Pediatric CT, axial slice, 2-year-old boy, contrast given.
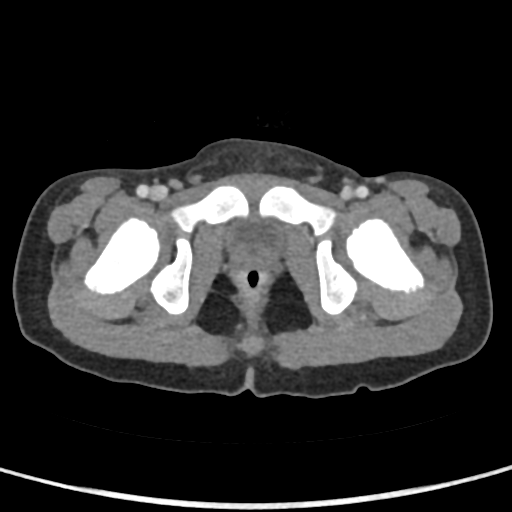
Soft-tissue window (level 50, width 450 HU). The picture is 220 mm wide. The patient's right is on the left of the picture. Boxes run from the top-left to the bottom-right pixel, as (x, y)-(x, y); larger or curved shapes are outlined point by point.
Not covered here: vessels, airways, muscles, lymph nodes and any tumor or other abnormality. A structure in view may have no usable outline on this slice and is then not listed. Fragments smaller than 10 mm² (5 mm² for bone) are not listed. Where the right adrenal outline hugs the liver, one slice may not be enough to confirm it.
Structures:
The urinary bladder is at outline (237, 218) (272, 218) (276, 220) (282, 231) (283, 245) (281, 251) (262, 259) (245, 259) (238, 257) (227, 241) (229, 225). Rectum: outline (256, 269) (266, 271) (267, 280) (265, 289) (261, 297) (257, 301) (250, 301) (243, 295) (238, 284) (237, 278) (239, 274) (242, 272). Prostate: (241, 260)-(266, 269). The right proximal femur is at outline (131, 218) (140, 218) (157, 234) (159, 252) (155, 264) (144, 276) (117, 295) (92, 291) (85, 281) (89, 268) (118, 225). Left proximal femur: outline (370, 217) (380, 218) (392, 228) (403, 250) (423, 276) (424, 287) (421, 290) (409, 295) (394, 292) (370, 281) (355, 270) (346, 255) (346, 237) (359, 223). The other bones are at outline (180, 238) (183, 238) (188, 242) (191, 251) (191, 266) (188, 278) (188, 305) (181, 313) (172, 314) (156, 301) (150, 289) (155, 277) (176, 259) (178, 251) (176, 242); outline (220, 186) (232, 186) (237, 188) (243, 194) (247, 201) (247, 214) (234, 215) (225, 221) (218, 223) (209, 223) (204, 219) (199, 219) (192, 226) (190, 231) (182, 229) (174, 218) (173, 212) (179, 208) (199, 202); outline (276, 186) (291, 188) (308, 202) (333, 212) (334, 216) (330, 226) (323, 233) (316, 235) (313, 226) (308, 221) (294, 224) (274, 215) (262, 215) (260, 213) (260, 201) (269, 190); outline (323, 240) (330, 241) (330, 251) (333, 260) (339, 264) (356, 283) (356, 290) (352, 300) (337, 314) (330, 314) (321, 306) (320, 280) (316, 253) (318, 245). Skin surface at outline (242, 136) (284, 140) (367, 174) (398, 171) (424, 174) (455, 189) (473, 212) (485, 249) (492, 320) (482, 346) (459, 363) (394, 387) (329, 397) (300, 397) (186, 393) (113, 381) (65, 363) (24, 334) (13, 300) (15, 261) (28, 216) (49, 186) (65, 176) (85, 170) (170, 164) (219, 140).